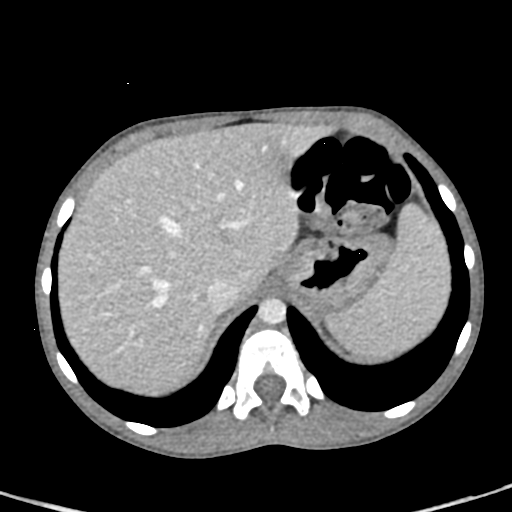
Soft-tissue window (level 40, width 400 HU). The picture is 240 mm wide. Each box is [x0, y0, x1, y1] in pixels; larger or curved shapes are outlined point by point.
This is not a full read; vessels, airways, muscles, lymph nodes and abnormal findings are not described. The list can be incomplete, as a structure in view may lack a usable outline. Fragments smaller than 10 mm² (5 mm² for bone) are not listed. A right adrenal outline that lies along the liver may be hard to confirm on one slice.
Pediatric CT, axial slice, 6-year-old girl, with contrast.
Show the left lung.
Outline 408,156 429,175 459,229 469,282 467,316 447,363 426,389 412,399 386,409 355,409 327,395 305,365 290,332 288,311 294,308 329,352 354,366 383,366 395,362 423,344 437,330 452,296 452,260 446,234 418,176 407,161.
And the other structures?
Right lung: outline 54,282 61,327 77,359 103,385 141,398 162,400 191,384 206,369 228,327 252,307 255,311 237,346 233,370 212,407 186,423 156,427 116,415 100,404 79,381 56,341 51,302
Liver: outline 257,123 329,126 332,129 318,135 287,163 285,178 297,222 293,241 274,261 260,284 213,322 192,367 174,387 158,394 144,394 106,383 84,363 70,343 59,300 60,246 82,196 105,168 148,142 219,127
Spinal canal: [254, 373, 285, 400]
Stomach: outline 380,231 388,233 394,242 386,263 361,296 322,317 315,315 278,276 279,268 314,237
Large intestine: outline 339,131 356,132 383,144 399,157 413,178 413,194 394,210 381,229 320,233 310,228 298,213 289,187 288,165 320,136
Spleen: outline 409,204 416,204 429,216 443,240 450,272 447,302 436,324 409,349 379,361 366,361 341,347 324,323 331,314 351,306 373,286 394,254 397,219
Bones: [41, 268, 51, 293]; [57, 198, 73, 226]; [57, 353, 76, 382]; [126, 422, 155, 435]; outline 264,330 277,331 289,340 296,354 303,384 305,385 312,376 319,386 323,396 321,398 305,392 308,408 303,415 292,404 282,403 286,380 274,371 269,361 265,363 252,386 261,400 259,405 252,407 242,419 234,413 235,401 225,408 218,408 226,386 236,391 243,345 254,334; [385, 402, 414, 417]; [439, 185, 455, 210]; [456, 322, 470, 353]; [464, 245, 474, 268]
Skin surface: outline 289,106 356,106 376,111 400,126 452,185 469,222 481,267 479,323 471,351 451,386 432,408 403,429 370,443 335,449 274,445 203,459 173,457 138,447 92,419 62,385 48,358 40,326 36,282 42,246 54,207 86,160 108,139 130,126 181,114